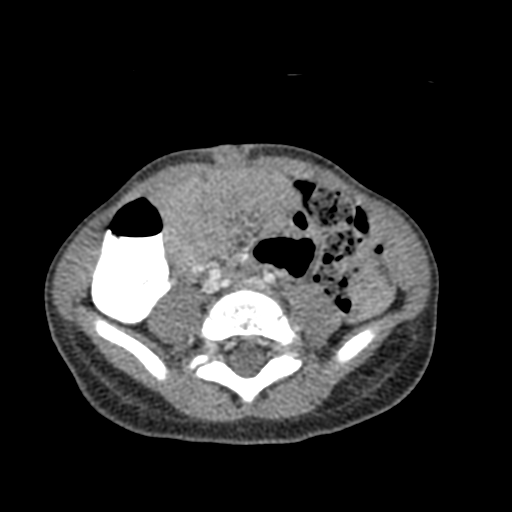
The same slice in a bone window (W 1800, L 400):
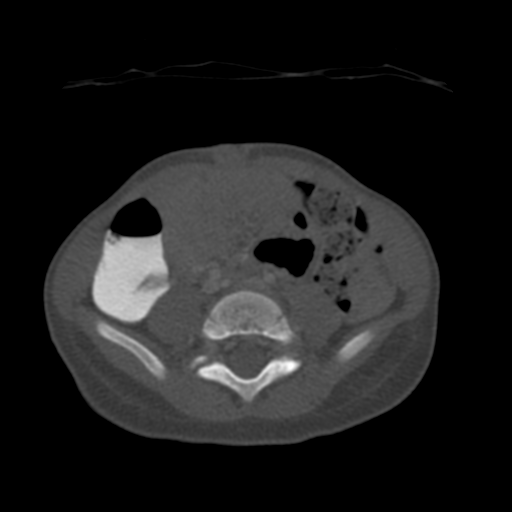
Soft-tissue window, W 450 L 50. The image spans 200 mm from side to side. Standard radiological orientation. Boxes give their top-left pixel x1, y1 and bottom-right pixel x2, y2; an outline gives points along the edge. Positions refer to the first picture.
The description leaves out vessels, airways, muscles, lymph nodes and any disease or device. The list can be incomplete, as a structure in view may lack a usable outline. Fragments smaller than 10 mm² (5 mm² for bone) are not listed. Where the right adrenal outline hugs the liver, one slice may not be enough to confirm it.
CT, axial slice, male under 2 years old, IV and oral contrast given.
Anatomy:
[{"structure": "small bowel", "location": ["outline [248, 165, 280, 172, 299, 208, 313, 224, 317, 251, 307, 278, 301, 283, 290, 283, 280, 278, 273, 268, 253, 275, 228, 277, 217, 259, 204, 266, 194, 264, 181, 278, 172, 269, 166, 252, 164, 237, 168, 220, 158, 193, 172, 182, 198, 170]"]},
{"structure": "large bowel", "location": ["outline [138, 194, 147, 195, 163, 216, 163, 253, 172, 283, 144, 320, 129, 324, 100, 311, 92, 300, 91, 287, 105, 223, 121, 204]", "outline [294, 177, 320, 178, 335, 184, 388, 229, 401, 276, 392, 302, 377, 315, 348, 323, 322, 291, 310, 283, 321, 241, 316, 224, 302, 208, 291, 184]"]},
{"structure": "bone", "location": ["outline [98, 319, 106, 322, 137, 340, 151, 351, 164, 365, 166, 370, 165, 377, 163, 379, 158, 379, 131, 352, 120, 345, 102, 337, 95, 328, 95, 322]", "outline [287, 353, 294, 354, 293, 357, 301, 362, 299, 367, 290, 374, 278, 378, 262, 388, 250, 401, 245, 401, 237, 392, 226, 385, 197, 376, 196, 372, 198, 368, 203, 365, 202, 363, 193, 368, 190, 367, 195, 357, 206, 355, 208, 357, 207, 363, 214, 360, 220, 361, 240, 377, 252, 378, 256, 376, 270, 360]", "outline [244, 289, 263, 294, 279, 306, 295, 334, 291, 342, 283, 345, 260, 334, 237, 334, 221, 340, 209, 340, 202, 334, 204, 321, 213, 306, 224, 296]", "x1=337 y1=329 x2=374 y2=362"]},
{"structure": "body surface (skin)", "location": ["outline [242, 143, 283, 144, 318, 154, 396, 204, 413, 219, 431, 248, 438, 275, 436, 329, 429, 361, 412, 390, 389, 409, 345, 429, 300, 441, 230, 445, 169, 440, 132, 432, 108, 420, 88, 403, 56, 348, 45, 311, 45, 284, 50, 265, 72, 231, 111, 200, 150, 162, 181, 150]"]}]